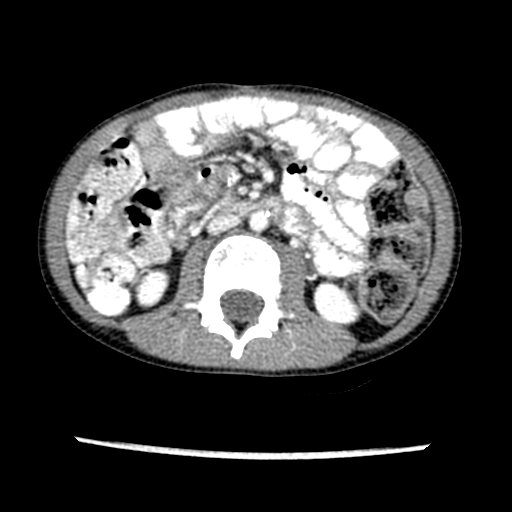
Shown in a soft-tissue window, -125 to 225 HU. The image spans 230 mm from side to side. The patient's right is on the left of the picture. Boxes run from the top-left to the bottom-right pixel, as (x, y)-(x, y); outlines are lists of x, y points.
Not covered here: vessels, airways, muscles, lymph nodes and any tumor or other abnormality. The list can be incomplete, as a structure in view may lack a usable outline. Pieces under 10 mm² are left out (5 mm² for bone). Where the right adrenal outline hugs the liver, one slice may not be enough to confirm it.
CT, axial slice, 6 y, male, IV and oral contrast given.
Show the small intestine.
Outline (244, 96) (278, 98) (338, 110) (373, 125) (396, 146) (396, 156) (364, 198) (369, 236) (362, 262) (350, 275) (318, 271) (307, 247) (284, 230) (285, 202) (281, 187) (284, 168) (272, 147) (255, 135) (224, 141) (207, 152) (209, 160) (231, 162) (243, 176) (192, 226) (179, 223) (164, 194) (147, 178) (144, 169) (149, 150) (157, 137) (153, 118) (156, 114) (210, 100).
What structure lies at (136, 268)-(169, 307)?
Right kidney.
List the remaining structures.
Large intestine: outline (140, 122) (148, 122) (154, 128) (153, 139) (144, 151) (141, 178) (160, 194) (175, 216) (176, 245) (166, 261) (146, 267) (138, 278) (126, 284) (130, 296) (127, 306) (119, 314) (108, 316) (89, 304) (71, 269) (66, 248) (66, 209) (78, 178) (93, 157) (117, 135); outline (399, 158) (407, 164) (429, 198) (431, 246) (429, 259) (404, 314) (393, 323) (383, 323) (362, 311) (347, 285) (366, 262) (370, 240) (366, 208) (369, 193)
Duodenum: outline (271, 195) (276, 195) (281, 200) (283, 210) (281, 213) (277, 215) (273, 215) (267, 208) (258, 208) (242, 216) (226, 208) (236, 202) (257, 202)
Left kidney: (314, 282)-(360, 324)
Bones: outline (238, 235) (259, 239) (277, 256) (281, 287) (275, 301) (282, 315) (277, 320) (277, 329) (270, 337) (252, 338) (244, 345) (241, 355) (235, 358) (231, 355) (232, 343) (221, 334) (210, 332) (201, 324) (202, 313) (196, 307) (186, 305) (197, 304) (203, 297) (205, 268) (212, 251) (226, 238) with a hole (232, 288) (251, 290) (265, 302) (259, 322) (238, 340) (223, 321) (219, 305) (219, 297)
Skin surface: outline (199, 83) (289, 83) (329, 90) (396, 118) (427, 143) (445, 170) (455, 193) (462, 239) (451, 290) (438, 314) (420, 335) (381, 359) (345, 371) (303, 377) (260, 377) (194, 373) (145, 363) (100, 343) (63, 314) (46, 287) (38, 260) (40, 211) (58, 166) (80, 138) (113, 114) (168, 90)